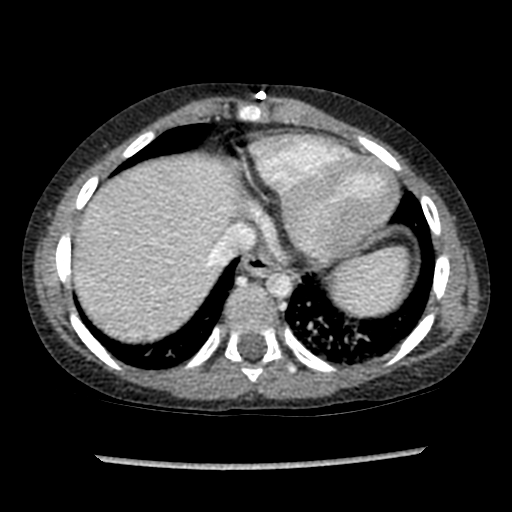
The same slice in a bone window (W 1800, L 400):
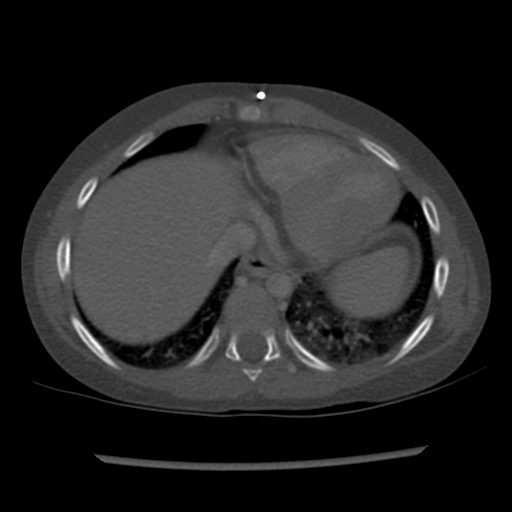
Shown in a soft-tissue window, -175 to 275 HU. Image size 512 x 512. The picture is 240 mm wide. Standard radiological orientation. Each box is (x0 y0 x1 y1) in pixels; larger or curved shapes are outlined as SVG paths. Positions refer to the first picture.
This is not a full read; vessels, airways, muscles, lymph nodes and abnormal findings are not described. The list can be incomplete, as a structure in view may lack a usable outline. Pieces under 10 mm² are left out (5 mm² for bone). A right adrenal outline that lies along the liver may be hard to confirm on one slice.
Transverse CT slice, 5 y, girl, IV and oral contrast given.
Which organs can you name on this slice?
Liver, right breast, right lung, vertebral canal, heart, esophagus, left lung, left breast and spleen.
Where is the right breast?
Outline M170 93L179 94L178 99L156 120L110 146L102 147L98 144L100 134L114 116L144 100Z; area 4.1 cm².
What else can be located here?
- Liver: outline M188 152L225 162L238 172L245 188L243 209L222 232L211 256L209 264L220 268V273L200 303L172 333L148 342L120 341L93 322L78 302L72 262L80 221L94 196L117 174L157 157Z; area 52.2 cm²
- Right lung: outline M115 345H118L119 347L137 346L144 348L145 349L141 356L143 358H146L148 361L152 362L147 366L128 363L114 353L113 348Z; outline M193 124H202L206 127L197 142L192 146L181 151L160 153L158 155L146 157L130 165L125 164L133 156L151 144L165 132L173 128L190 126Z; outline M223 277L225 278L227 287L219 292L218 298L221 302L219 314L204 341L191 354L183 356L176 351L175 347H166L165 341L183 329L192 320L204 305L220 279Z; area 7.6 cm²
- Vertebral canal: outline M251 334L258 335L263 340L265 345L263 353L258 358L253 360L243 356L239 352L238 347L240 340Z
- Heart: outline M274 129L300 130L354 146L383 162L399 182L395 205L369 238L327 265L312 269L284 266L274 257L254 220L239 147L252 132Z; area 36.1 cm²
- Esophagus: outline M254 253H261L269 256L276 264L275 269L271 273L263 276H255L244 272L241 268V263L243 259Z; area 1.4 cm²
- Left lung: outline M407 193L421 208L431 244L433 273L423 309L412 330L386 353L350 365L328 361L308 349L286 322L284 313L289 297L302 276L314 273L331 301L350 317L375 318L399 310L419 282L423 263L418 235L410 225L393 218Z; area 18.2 cm²
- Left breast: outline M336 98L353 100L386 116L407 132L411 140V145L408 147L397 145L339 113L330 104V101Z; area 3.5 cm²
- Spleen: outline M391 247L405 248L411 255L407 284L401 298L391 307L378 313L354 315L341 311L331 294L337 269L353 258Z; area 9.2 cm²
- Bone: outline M67 234L68 235L66 236L69 238L70 242V272L65 276L66 280H62L60 279L57 273L55 265V253L60 240Z; outline M73 315L80 321L100 344L108 356L117 365L118 368L108 365L85 344L71 323V318Z; (75 178 97 208); (123 132 153 156); (189 328 219 366); (225 332 240 361); (240 106 260 119); (242 368 262 381); (262 328 280 362); outline M287 328L294 338L305 349L327 364L330 367V369L327 371H322L312 368L302 362L298 358L294 350L285 341L284 334Z; (289 366 295 372); outline M359 137H364L382 147L395 159L399 165V168L396 169L387 165L375 154L368 150L360 142Z; outline M430 315L432 316V323L426 334L407 353L389 364L388 363L399 352L402 344L411 333L424 318Z; (421 196 440 233); outline M442 257H444L447 260L449 265V274L448 280L445 285L444 294L439 297L434 289L433 282L436 263Z
- Body surface (skin): outline M212 82L307 86L348 96L397 122L436 157L458 188L477 225L486 253L490 283L489 304L479 334L464 359L449 375L414 395L396 401L358 402L303 410L190 414L152 409L108 396L79 381L53 358L34 327L22 282L24 237L40 196L78 145L125 108L164 90Z